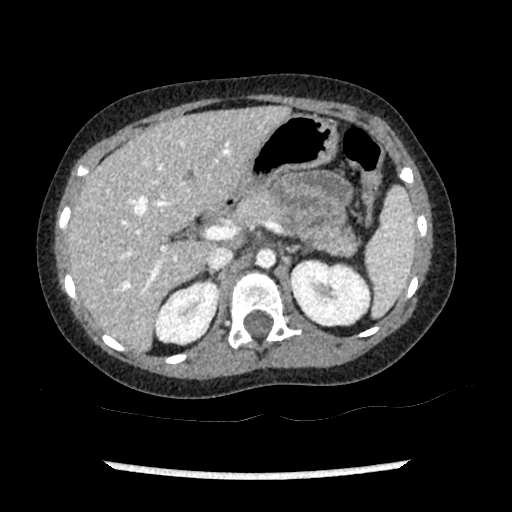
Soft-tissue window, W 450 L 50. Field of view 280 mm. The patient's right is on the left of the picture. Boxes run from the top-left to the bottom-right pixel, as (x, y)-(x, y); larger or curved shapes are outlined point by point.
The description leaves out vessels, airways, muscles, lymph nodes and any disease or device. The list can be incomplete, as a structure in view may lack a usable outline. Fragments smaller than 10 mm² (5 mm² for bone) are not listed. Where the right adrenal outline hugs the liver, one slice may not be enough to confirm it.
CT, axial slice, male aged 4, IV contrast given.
On this slice:
- Liver: outline (266, 106) (289, 106) (291, 112) (271, 128) (247, 163) (237, 188) (218, 204) (216, 223) (209, 227) (187, 227) (168, 239) (169, 242) (214, 243) (204, 268) (162, 298) (155, 312) (148, 349) (137, 351) (124, 345) (105, 331) (88, 311) (72, 271) (67, 231) (84, 182) (112, 153) (162, 122) (201, 112)
- Right kidney: outline (201, 280) (213, 282) (219, 291) (217, 307) (206, 331) (195, 341) (186, 344) (161, 341) (155, 331) (156, 318) (161, 307) (175, 291)
- Stomach: outline (297, 113) (317, 114) (335, 126) (337, 148) (330, 161) (317, 167) (285, 171) (266, 189) (250, 192) (220, 211) (220, 204) (238, 190) (250, 162) (270, 132) (282, 120)
- Pancreas: outline (254, 193) (268, 194) (276, 199) (284, 208) (283, 218) (281, 220) (266, 220) (243, 219) (239, 217) (235, 212) (237, 203) (245, 196); outline (320, 224) (341, 224) (352, 227) (359, 237) (357, 251) (349, 257) (338, 257) (311, 247) (303, 243) (298, 238) (297, 232) (301, 227)
- Spinal canal: outline (256, 311) (267, 314) (273, 321) (273, 325) (268, 332) (258, 337) (251, 334) (245, 325) (246, 317) (250, 313)
- Small intestine: outline (318, 169) (335, 172) (352, 183) (353, 196) (346, 207) (347, 219) (345, 222) (303, 224) (296, 229) (295, 235) (289, 236) (282, 224) (286, 217) (286, 208) (269, 193) (269, 190) (284, 174)
- Left kidney: outline (312, 259) (328, 265) (347, 264) (365, 280) (370, 291) (370, 304) (366, 313) (351, 325) (320, 325) (310, 318) (297, 302) (291, 286) (291, 271) (299, 263)
- Large intestine: outline (351, 125) (360, 126) (366, 130) (384, 152) (381, 187) (375, 205) (374, 222) (371, 229) (367, 228) (364, 224) (365, 207) (362, 201) (362, 186) (358, 172) (346, 163) (341, 152) (342, 134)
- Spleen: outline (395, 184) (405, 190) (411, 206) (415, 234) (413, 260) (407, 280) (393, 303) (384, 314) (373, 317) (371, 311) (374, 288) (364, 262) (364, 253) (380, 226) (386, 195)
- Bones: (59, 207)-(70, 228); (64, 275)-(75, 297); (77, 166)-(88, 175); (102, 335)-(123, 350); (166, 354)-(185, 364); outline (252, 273) (265, 275) (274, 283) (281, 300) (282, 315) (286, 318) (285, 325) (291, 330) (300, 330) (299, 334) (294, 334) (281, 340) (269, 341) (267, 337) (274, 319) (265, 310) (255, 308) (243, 318) (243, 326) (251, 339) (241, 343) (236, 348) (230, 344) (228, 338) (232, 326) (231, 310) (234, 287) (244, 276); (360, 326)-(378, 336); (400, 167)-(413, 183); (407, 277)-(417, 297); (417, 215)-(426, 235)
- Skin surface: outline (280, 73) (323, 76) (355, 84) (381, 97) (404, 119) (436, 169) (453, 216) (456, 264) (445, 304) (425, 333) (403, 356) (382, 371) (350, 383) (268, 385) (211, 398) (179, 399) (145, 393) (116, 381) (67, 341) (52, 317) (40, 283) (36, 255) (38, 223) (46, 193) (64, 153) (94, 115) (130, 94) (180, 82)